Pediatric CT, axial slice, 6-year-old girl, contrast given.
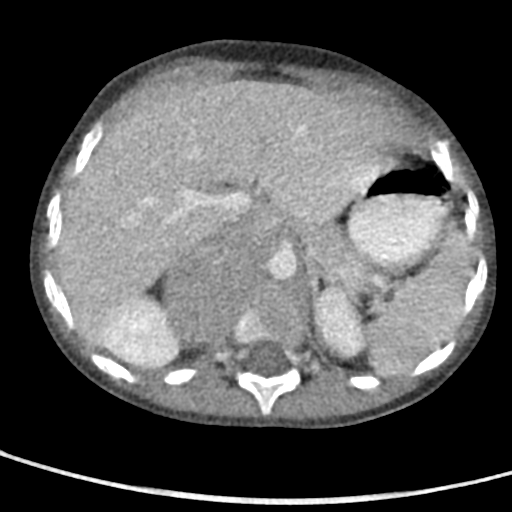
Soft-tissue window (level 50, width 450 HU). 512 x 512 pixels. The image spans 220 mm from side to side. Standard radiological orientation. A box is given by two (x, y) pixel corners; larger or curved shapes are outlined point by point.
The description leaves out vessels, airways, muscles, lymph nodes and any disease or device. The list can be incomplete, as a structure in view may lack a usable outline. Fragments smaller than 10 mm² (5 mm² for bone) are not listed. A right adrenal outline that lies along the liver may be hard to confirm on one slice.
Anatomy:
Vertebral canal at (246, 341)-(285, 374). Liver: outline (234, 81) (295, 86) (377, 114) (410, 130) (426, 150) (405, 149) (394, 154) (337, 216) (324, 222) (306, 221) (292, 215) (260, 188) (249, 183) (223, 175) (207, 178) (204, 185) (210, 198) (209, 207) (223, 218) (220, 230) (187, 249) (150, 285) (114, 302) (99, 324) (99, 344) (92, 344) (77, 326) (58, 263) (64, 221) (82, 173) (107, 134) (134, 112) (184, 90). Spleen: outline (451, 220) (463, 233) (469, 250) (459, 323) (447, 339) (405, 373) (391, 377) (378, 375) (366, 355) (363, 325) (376, 318) (400, 287) (428, 265). Stomach: outline (407, 151) (428, 156) (444, 174) (452, 188) (451, 209) (418, 262) (399, 270) (379, 269) (361, 279) (354, 274) (345, 256) (350, 214) (364, 186) (392, 158). Pancreas at outline (297, 222) (304, 222) (314, 225) (330, 225) (335, 227) (342, 234) (344, 239) (343, 253) (354, 276) (353, 279) (348, 279) (341, 275) (320, 256) (301, 234) (297, 227). The left adrenal is at outline (307, 257) (322, 269) (328, 276) (327, 280) (321, 276) (318, 277) (318, 293) (315, 300) (314, 310) (312, 283) (306, 262). Right kidney at outline (137, 295) (152, 300) (163, 310) (176, 337) (177, 355) (162, 365) (150, 367) (131, 363) (111, 352) (102, 341) (100, 331) (109, 311) (120, 301). The left kidney is at (316, 286)-(363, 356). Bone at outline (47, 272) (50, 274) (55, 284) (59, 287) (66, 299) (72, 317) (72, 327) (69, 326) (65, 318) (47, 295) (46, 287) (44, 284); (48, 194)-(61, 245); (74, 126)-(101, 174); (92, 355)-(134, 381); (164, 369)-(195, 384); outline (293, 369) (296, 370) (299, 375) (298, 383) (293, 389) (279, 394) (273, 401) (267, 413) (263, 412) (260, 402) (255, 395) (239, 384) (238, 374) (249, 372) (267, 379) (281, 376); (350, 376)-(378, 389); (413, 342)-(453, 374); (432, 142)-(453, 180); outline (481, 259) (483, 259) (486, 268) (485, 282) (483, 288) (474, 300) (471, 308) (464, 313) (463, 308) (466, 304) (465, 292) (468, 284) (477, 273); (465, 192)-(477, 238). The body surface (skin) is at outline (226, 38) (296, 42) (361, 60) (426, 100) (449, 126) (471, 160) (487, 196) (495, 229) (497, 285) (494, 305) (487, 326) (469, 356) (441, 386) (419, 401) (369, 421) (327, 429) (238, 429) (187, 423) (150, 413) (108, 393) (76, 369) (50, 336) (32, 293) (29, 242) (44, 180) (64, 141) (94, 97) (122, 71) (174, 48).